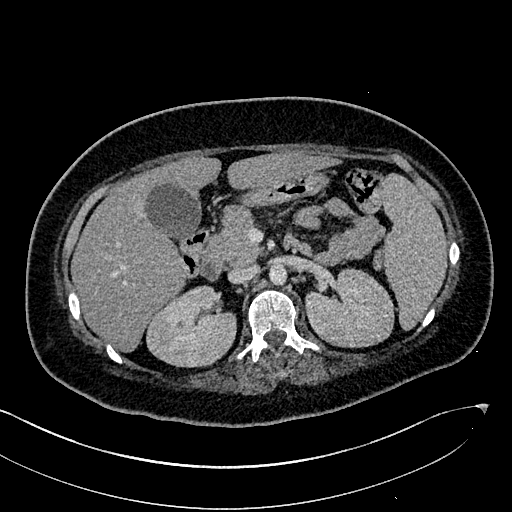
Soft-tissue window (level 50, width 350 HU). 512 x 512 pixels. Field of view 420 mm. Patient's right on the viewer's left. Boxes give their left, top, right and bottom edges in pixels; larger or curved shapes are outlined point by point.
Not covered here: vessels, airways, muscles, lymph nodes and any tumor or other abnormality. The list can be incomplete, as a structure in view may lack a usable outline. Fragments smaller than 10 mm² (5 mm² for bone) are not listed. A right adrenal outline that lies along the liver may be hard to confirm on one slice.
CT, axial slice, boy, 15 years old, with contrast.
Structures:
The spinal canal is at outline (271, 330) (281, 330) (286, 333) (283, 342) (279, 346) (273, 346) (263, 338) (263, 336). The liver is at outline (195, 157) (213, 157) (220, 161) (218, 174) (199, 190) (199, 195) (179, 181) (161, 179) (143, 197) (141, 212) (148, 223) (177, 248) (185, 283) (145, 326) (137, 346) (124, 353) (88, 326) (71, 276) (72, 256) (89, 218) (114, 188) (142, 172); outline (281, 151) (302, 152) (341, 161) (266, 185) (236, 189) (230, 184) (227, 171) (233, 162). The gallbladder is at outline (164, 180) (177, 182) (185, 187) (197, 198) (201, 205) (201, 219) (197, 228) (191, 235) (181, 240) (172, 239) (158, 231) (143, 212) (146, 194) (155, 184). The spleen is at outline (389, 173) (403, 176) (425, 196) (439, 217) (446, 241) (447, 265) (441, 286) (420, 318) (407, 330) (399, 322) (397, 299) (384, 267) (385, 243) (392, 223) (383, 208) (382, 185). Stomach at outline (311, 172) (323, 173) (329, 177) (329, 183) (323, 189) (314, 194) (260, 206) (246, 206) (239, 203) (237, 200) (239, 195) (250, 190). Pancreas: outline (234, 204) (241, 205) (252, 213) (254, 220) (247, 230) (247, 238) (260, 246) (260, 252) (256, 260) (252, 264) (241, 268) (229, 267) (208, 242) (211, 236) (221, 230) (223, 226) (222, 215) (225, 208). Duodenum at outline (206, 246) (208, 246) (219, 257) (222, 264) (221, 273) (215, 280) (209, 280) (205, 278) (200, 271) (200, 262). Small intestine: outline (334, 196) (357, 212) (375, 214) (385, 229) (382, 239) (360, 259) (350, 259) (332, 267) (318, 264) (293, 247) (285, 250) (282, 241) (286, 232) (301, 242) (309, 244) (312, 250) (318, 253) (329, 247) (329, 237) (332, 233) (347, 230) (353, 225) (349, 217) (340, 218) (325, 214) (319, 217) (321, 225) (317, 230) (297, 227) (290, 223) (299, 208) (322, 204). Large intestine: outline (202, 227) (207, 228) (212, 232) (212, 234) (207, 239) (207, 242) (201, 252) (199, 260) (199, 274) (189, 279) (186, 276) (186, 271) (178, 248) (178, 243) (189, 238); outline (355, 167) (365, 170) (376, 170) (382, 174) (381, 205) (374, 213) (361, 211) (357, 207) (346, 185) (346, 172) (350, 168); outline (382, 244) (384, 244) (383, 267) (377, 270) (373, 267) (373, 256) (375, 251). Right kidney: outline (202, 285) (211, 286) (215, 298) (199, 312) (199, 317) (226, 311) (232, 313) (236, 322) (233, 342) (220, 358) (205, 365) (179, 367) (166, 363) (153, 355) (147, 347) (148, 326) (166, 305). The left kidney is at outline (346, 268) (366, 272) (391, 298) (394, 308) (392, 331) (385, 339) (373, 345) (357, 348) (332, 345) (315, 332) (306, 314) (306, 294) (311, 290) (324, 296) (333, 296) (337, 290) (338, 276). Skeleton at outline (71, 294) (73, 294) (76, 297) (79, 303) (79, 315) (77, 318) (74, 317) (70, 310) (69, 297); left=107, top=345, right=121, bottom=362; outline (268, 291) (279, 292) (291, 301) (295, 310) (293, 319) (295, 331) (304, 340) (315, 344) (317, 349) (305, 347) (301, 353) (291, 345) (284, 343) (287, 336) (285, 331) (268, 330) (263, 335) (263, 340) (267, 345) (260, 350) (255, 360) (252, 358) (252, 350) (250, 348) (238, 357) (252, 341) (252, 326) (249, 320) (250, 306) (260, 294); left=423, top=310, right=433, bottom=325; left=450, top=244, right=459, bottom=263. The outer skin contour is at outline (271, 96) (325, 98) (373, 110) (420, 134) (457, 168) (479, 204) (493, 256) (491, 307) (483, 333) (473, 349) (452, 365) (337, 411) (251, 427) (209, 427) (123, 413) (99, 405) (54, 379) (34, 352) (25, 307) (30, 238) (38, 213) (54, 185) (87, 148) (112, 130) (137, 118) (198, 102).